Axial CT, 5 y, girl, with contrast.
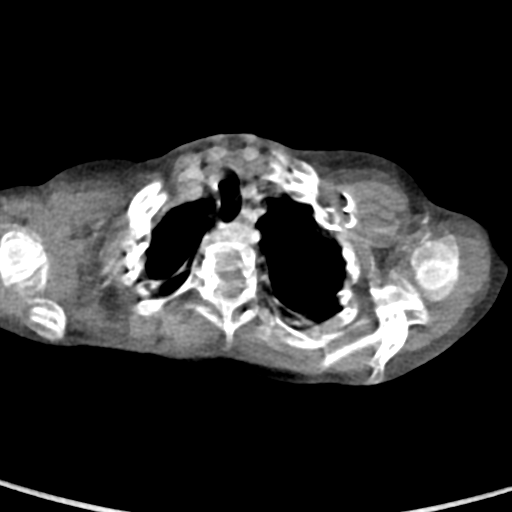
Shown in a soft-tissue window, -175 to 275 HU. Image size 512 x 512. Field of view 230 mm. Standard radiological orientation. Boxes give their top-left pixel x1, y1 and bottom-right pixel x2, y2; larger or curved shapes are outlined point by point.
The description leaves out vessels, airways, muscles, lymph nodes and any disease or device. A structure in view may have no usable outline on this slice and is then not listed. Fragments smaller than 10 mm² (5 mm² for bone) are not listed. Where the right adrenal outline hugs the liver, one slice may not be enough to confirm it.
On this slice:
- Right lung: outline [202, 201, 209, 202, 212, 208, 205, 214, 209, 222, 198, 243, 171, 274, 166, 277, 151, 276, 146, 264, 154, 230, 173, 209]; x1=166 y1=274 x2=185 y2=287
- Left lung: outline [273, 200, 279, 201, 281, 208, 287, 203, 301, 210, 314, 222, 314, 230, 322, 238, 334, 242, 339, 249, 343, 263, 339, 285, 331, 299, 319, 307, 295, 309, 277, 295, 266, 254, 260, 244, 264, 233, 258, 226, 258, 221, 270, 210]
- Esophagus: x1=238 y1=216 x2=250 y2=225
- Bone: outline [11, 231, 22, 231, 41, 245, 47, 262, 46, 278, 42, 287, 38, 287, 41, 279, 39, 277, 41, 266, 36, 268, 33, 273, 24, 280, 28, 282, 34, 278, 31, 284, 20, 287, 16, 282, 8, 285, 4, 283, 0, 268, 0, 247, 3, 236]; outline [41, 299, 53, 301, 62, 310, 64, 316, 64, 325, 60, 335, 58, 335, 51, 328, 31, 318, 33, 314, 33, 303]; outline [155, 182, 160, 184, 158, 193, 165, 194, 166, 198, 150, 218, 149, 233, 133, 240, 136, 245, 142, 242, 147, 242, 148, 244, 139, 257, 141, 268, 137, 276, 127, 284, 122, 278, 130, 271, 124, 263, 124, 260, 128, 253, 128, 249, 131, 246, 124, 245, 123, 243, 130, 235, 128, 210, 134, 197, 145, 187]; x1=137 y1=300 x2=164 y2=315; outline [221, 223, 236, 223, 242, 230, 247, 227, 258, 234, 256, 241, 247, 243, 255, 256, 252, 272, 255, 276, 254, 295, 232, 310, 231, 321, 238, 321, 248, 310, 256, 312, 240, 324, 230, 337, 221, 326, 196, 309, 198, 306, 206, 308, 220, 322, 224, 320, 222, 311, 205, 299, 196, 287, 189, 287, 175, 295, 190, 276, 192, 282, 196, 280, 200, 286, 205, 284, 195, 270, 201, 268, 206, 257, 204, 247, 213, 244, 216, 241, 214, 236, 222, 231, 219, 227]; outline [273, 163, 278, 164, 284, 172, 290, 175, 294, 172, 294, 170, 308, 174, 309, 172, 303, 166, 303, 164, 307, 165, 313, 170, 318, 179, 315, 202, 323, 210, 326, 227, 316, 219, 316, 212, 311, 203, 297, 199, 303, 195, 301, 193, 294, 190, 287, 190, 280, 183, 267, 177, 275, 171, 272, 166]; outline [276, 318, 279, 319, 287, 327, 302, 333, 309, 338, 316, 340, 325, 334, 340, 333, 337, 336, 330, 339, 323, 346, 315, 348, 297, 347, 291, 345, 285, 340, 286, 338, 296, 337, 277, 323, 275, 320]; outline [406, 284, 410, 285, 418, 294, 427, 319, 425, 322, 410, 323, 407, 326, 407, 335, 402, 346, 383, 365, 381, 380, 376, 383, 367, 381, 373, 371, 370, 362, 380, 341, 355, 349, 326, 366, 323, 364, 327, 354, 373, 334, 380, 327, 380, 319, 376, 313, 379, 303, 372, 295, 371, 288, 381, 289, 392, 285, 407, 292, 409, 290]; x1=339 y1=289 x2=351 y2=304; x1=339 y1=307 x2=356 y2=324; x1=343 y1=241 x2=359 y2=280; outline [436, 244, 442, 244, 453, 253, 456, 253, 458, 262, 457, 278, 452, 283, 448, 291, 439, 298, 434, 296, 437, 297, 440, 294, 440, 290, 429, 290, 419, 282, 416, 277, 416, 268, 412, 263, 412, 260, 415, 260, 415, 265, 418, 267, 423, 261, 433, 258, 436, 253, 434, 250, 434, 246]
- Body surface (skin): outline [241, 130, 264, 132, 302, 148, 351, 149, 383, 156, 408, 171, 439, 203, 476, 216, 487, 227, 510, 266, 507, 281, 495, 302, 463, 337, 432, 360, 393, 380, 362, 387, 296, 385, 230, 371, 169, 369, 111, 357, 69, 353, 1, 334, 1, 187, 38, 182, 89, 160, 149, 157, 203, 136]